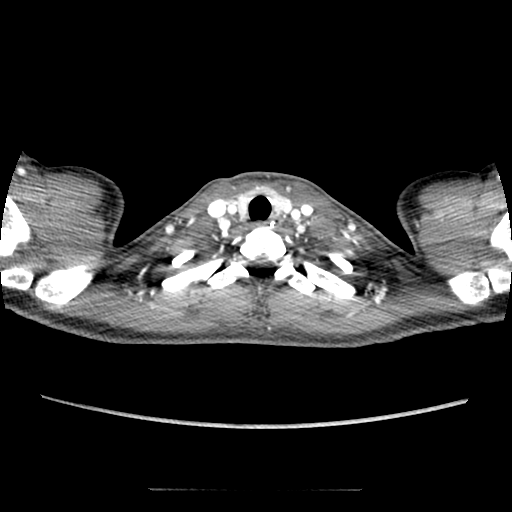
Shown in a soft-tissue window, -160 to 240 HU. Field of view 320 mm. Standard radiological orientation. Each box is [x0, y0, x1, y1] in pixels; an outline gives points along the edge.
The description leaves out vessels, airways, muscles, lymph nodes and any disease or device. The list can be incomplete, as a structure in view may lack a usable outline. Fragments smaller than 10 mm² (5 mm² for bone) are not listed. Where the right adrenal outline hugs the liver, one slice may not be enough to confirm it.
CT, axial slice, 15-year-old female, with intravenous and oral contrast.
On this slice:
| Label | Position |
|---|---|
| Spinal canal | [250, 255, 273, 278] |
| Esophagus | [261, 216, 282, 229] |
| Skeleton | outline 8,198 10,198 16,205 27,223 29,229 29,236 25,241 20,241 17,243 10,254 1,255 0,245 2,231 4,226 10,219 7,206; [2, 268, 31, 289]; [36, 265, 90, 305]; outline 212,260 221,261 216,270 217,272 224,270 232,262 242,261 243,266 247,271 247,275 238,276 233,282 221,288 212,288 206,280 198,279 190,282 181,292 177,294 168,293 164,290 162,284 167,278; [172, 250, 193, 267]; outline 260,227 269,228 281,238 285,247 285,254 289,257 293,268 298,273 305,276 307,274 305,264 307,262 313,264 350,285 354,290 353,296 350,299 339,300 319,286 313,289 311,295 301,293 289,283 291,275 282,279 276,278 275,273 280,266 281,258 272,260 263,253 252,259 247,258 240,248 246,236; [330, 254, 351, 273]; [450, 268, 509, 303]; outline 505,215 507,215 508,219 509,238 511,245 510,259 504,250 493,245 491,242 492,232 |
| Outer skin contour | outline 25,158 51,166 87,168 111,180 123,197 118,229 123,240 140,235 213,180 245,172 266,171 308,180 386,237 402,243 405,235 397,215 397,202 408,185 437,172 489,168 499,179 510,211 510,298 502,315 489,323 359,347 250,343 128,344 104,342 60,331 17,314 1,297 1,212 14,172 |